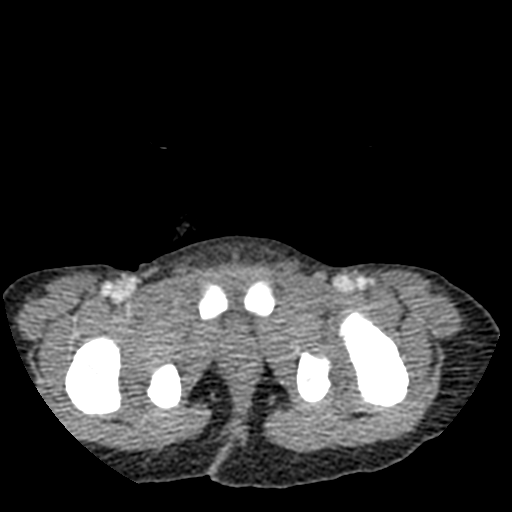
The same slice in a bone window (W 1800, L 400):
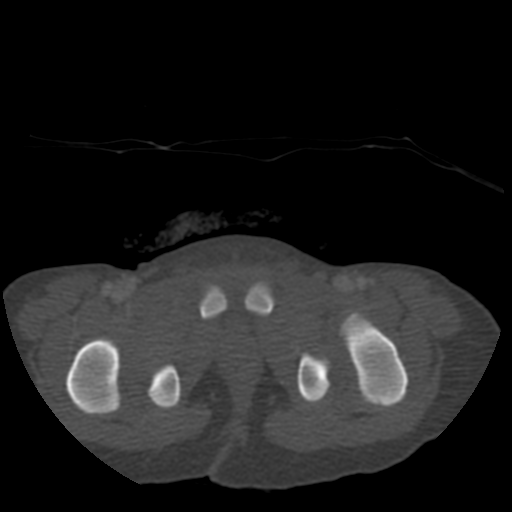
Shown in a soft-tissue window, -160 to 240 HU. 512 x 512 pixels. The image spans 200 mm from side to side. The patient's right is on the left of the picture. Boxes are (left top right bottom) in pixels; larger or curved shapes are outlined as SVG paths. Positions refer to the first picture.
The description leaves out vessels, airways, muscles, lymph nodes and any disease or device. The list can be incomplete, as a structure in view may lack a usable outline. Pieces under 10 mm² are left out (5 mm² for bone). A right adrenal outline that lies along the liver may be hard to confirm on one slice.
Axial CT image, boy under 2 years old, with intravenous and oral contrast.
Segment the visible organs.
Right proximal femur: outline M99 341L110 342L118 352L116 388L119 394V403L113 410L90 413L81 410L74 403L66 389V378L76 353L86 344Z. Rectum: (221 358 253 383). The prostate is at (223 332 254 356). Left proximal femur: outline M354 312H359L397 349L408 379L403 398L398 403L378 405L362 398L358 373L346 344V338L339 334L341 327Z. The other bones are at (147 364 181 408); (199 285 227 319); (244 282 274 315); (297 352 330 402). Skin surface at outline M210 234L268 238L337 264H404L443 276L480 303L495 327L494 344L477 383L456 414L436 435L403 459L374 471L283 488L235 487L203 479L149 482L125 475L87 448L48 405L22 359L2 297L14 282L39 270L84 264L133 266L184 240Z.